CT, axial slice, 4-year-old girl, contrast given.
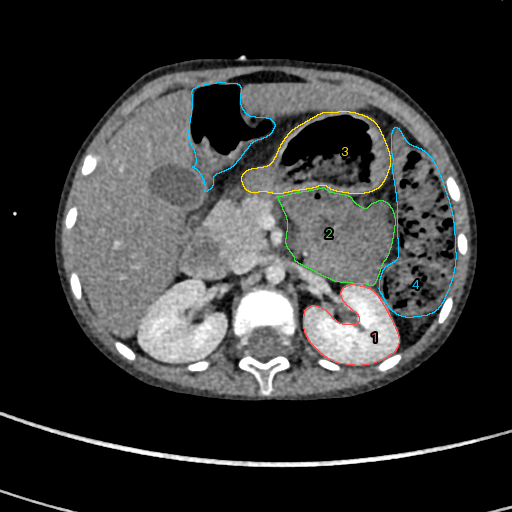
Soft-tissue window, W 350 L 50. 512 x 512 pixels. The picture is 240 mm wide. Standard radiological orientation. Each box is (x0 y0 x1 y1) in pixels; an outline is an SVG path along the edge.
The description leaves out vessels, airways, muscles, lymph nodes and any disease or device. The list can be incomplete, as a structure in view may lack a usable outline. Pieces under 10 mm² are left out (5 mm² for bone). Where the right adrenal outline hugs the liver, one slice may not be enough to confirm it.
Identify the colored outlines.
1: left kidney
2: small intestine
3: stomach
4: large intestine
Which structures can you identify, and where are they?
The spinal canal is at (247 327 281 359). The liver is at outline M182 90H187L190 97L184 134L193 154V163L161 160L148 172L144 183L148 196L182 215L179 255L167 287L144 308L132 333L123 337L112 332L100 320L82 284L76 254L80 207L100 158L127 119L146 103Z; outline M251 83H326L363 98L368 106L364 109L317 110L292 116L253 114L249 113L242 103L243 90Z. Gallbladder at (147 162 203 208). The stomach is at outline M338 111L362 114L379 127L389 151L390 166L378 188L364 193L336 191L325 185L283 193L250 192L244 188L242 174L248 169L268 165L292 129L322 112Z. Pancreas: outline M252 194L266 196L274 206L272 211L263 214L256 221L257 226L267 238L269 246L262 251L254 253L227 255L213 236L212 222L222 209Z. The duodenum is at outline M221 198H228L230 203L226 204L214 215L210 224V232L214 241L227 259V272L221 277L212 279H206L200 276L193 277L178 268L181 255L197 227Z. Small intestine at outline M322 187L348 195L364 208L378 200L387 202L392 208L395 217L392 243L373 285L334 281L295 261L287 248V220L277 196Z. The large intestine is at outline M216 82L239 84L240 103L244 111L250 116L270 118L275 126L269 135L251 143L233 166L217 173L213 177L212 187L204 191V181L192 167L196 158L187 136L192 108L191 91L199 85Z; outline M394 127L399 128L410 144L424 150L434 161L454 222L456 259L449 289L438 309L413 317L392 311L378 288L382 270L398 256L397 202L391 153Z. Right kidney: outline M196 278L203 280L205 292L183 312L185 320L190 325H199L207 308L223 312L227 318L225 333L218 345L201 359L183 363L156 359L144 351L138 342L136 329L140 317L160 294L174 284Z. The left kidney is at outline M350 284L373 290L397 330L399 343L396 350L379 361L361 365L335 362L320 353L304 332V310L311 305L325 309L340 323L358 322V315L345 304L340 295L342 288Z. The skeleton is at (66 208 76 228); (71 274 80 297); (82 156 96 174); (116 343 134 359); (189 361 207 370); (235 290 293 334); outline M248 356L262 364H265L279 356L287 360L289 365L286 368L278 370L273 374L271 378V389L268 393L260 392V381L250 371L240 367V361Z; (319 360 338 370); (379 355 400 370); (439 298 452 322); (447 178 459 200); (458 234 467 253). Outer skin contour: outline M238 57L337 63L374 72L401 88L428 114L459 162L471 195L477 233L476 264L469 295L442 345L420 365L386 385L349 397L311 401H234L175 393L145 383L117 366L91 342L70 309L56 265L55 228L62 188L82 143L108 108L148 72L186 60Z.